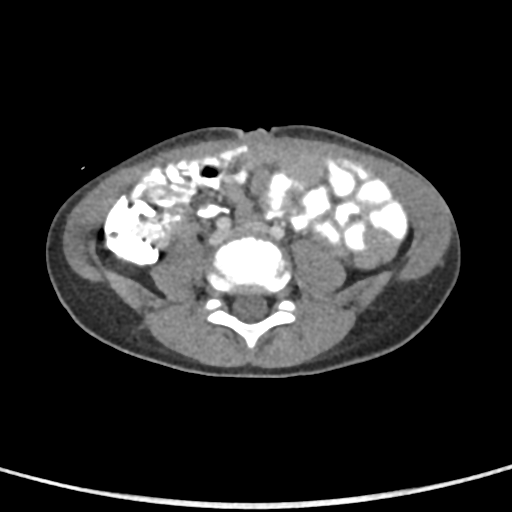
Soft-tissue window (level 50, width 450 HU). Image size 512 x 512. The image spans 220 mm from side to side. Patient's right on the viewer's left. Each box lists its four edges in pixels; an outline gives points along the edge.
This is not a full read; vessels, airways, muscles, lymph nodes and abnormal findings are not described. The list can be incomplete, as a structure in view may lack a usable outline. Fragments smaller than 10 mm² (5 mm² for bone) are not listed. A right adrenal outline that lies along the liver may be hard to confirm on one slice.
Axial CT, 2 y, male, with contrast.
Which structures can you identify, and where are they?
[{"structure": "large intestine", "location": ["outline (122, 194) (126, 194) (133, 202) (138, 199) (142, 200) (155, 211) (155, 214) (151, 217) (140, 216) (137, 225) (131, 233) (149, 238) (160, 250) (165, 252) (159, 261) (146, 265) (133, 263) (114, 254) (107, 246) (104, 240) (104, 220) (111, 207)", "outline (396, 240) (399, 242) (400, 245) (399, 251) (386, 264) (372, 269) (359, 269) (354, 265) (352, 261) (352, 256) (354, 254) (366, 252)"], "area": "about 6.5 cm² on this slice"},
{"structure": "small intestine", "location": ["outline (244, 144) (329, 154) (363, 166) (381, 178) (397, 198) (407, 221) (404, 238) (353, 252) (348, 264) (314, 241) (304, 229) (296, 233) (282, 219) (237, 222) (232, 203) (223, 193) (199, 185) (189, 203) (193, 208) (210, 202) (226, 207) (230, 212) (198, 219) (199, 235) (196, 238) (180, 241) (165, 250) (159, 248) (150, 236) (134, 233) (140, 218) (153, 218) (157, 213) (142, 198) (133, 200) (126, 191) (140, 177) (163, 164) (194, 159) with a hole (251, 170) (254, 175) (250, 191) (259, 197) (265, 210) (262, 214) (253, 210) (255, 202) (242, 190)"], "area": "about 36.1 cm² on this slice"},
{"structure": "skeleton", "location": ["left=206, top=299, right=220, bottom=309", "outline (285, 300) (291, 302) (294, 305) (294, 308) (290, 312) (294, 316) (293, 321) (270, 327) (257, 338) (252, 347) (249, 347) (245, 338) (231, 327) (217, 324) (208, 320) (208, 316) (210, 314) (215, 311) (221, 310) (245, 324) (255, 324) (277, 312) (279, 310) (278, 306)", "outline (247, 237) (268, 241) (279, 250) (283, 266) (281, 270) (277, 271) (277, 275) (281, 277) (286, 272) (289, 274) (288, 280) (281, 289) (270, 291) (261, 285) (244, 283) (234, 284) (228, 290) (218, 290) (210, 282) (209, 276) (211, 274) (220, 278) (225, 277) (214, 264) (218, 250) (229, 242)"]},
{"structure": "outer skin contour", "location": ["outline (282, 125) (316, 126) (373, 145) (408, 164) (440, 194) (457, 229) (459, 270) (449, 295) (423, 329) (389, 353) (339, 369) (290, 377) (222, 377) (182, 371) (130, 355) (95, 338) (71, 317) (52, 285) (46, 244) (57, 212) (74, 192) (122, 160) (183, 132) (205, 127)"]}]